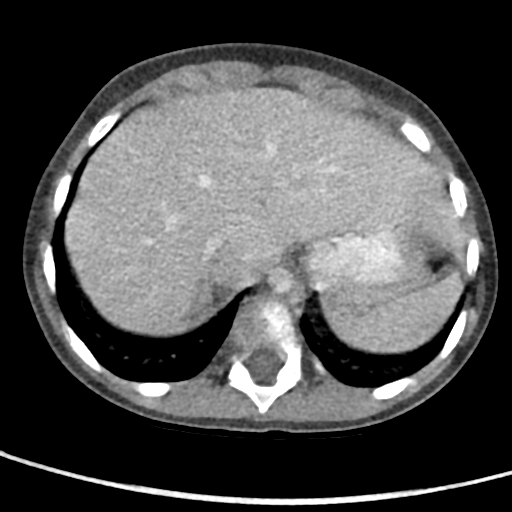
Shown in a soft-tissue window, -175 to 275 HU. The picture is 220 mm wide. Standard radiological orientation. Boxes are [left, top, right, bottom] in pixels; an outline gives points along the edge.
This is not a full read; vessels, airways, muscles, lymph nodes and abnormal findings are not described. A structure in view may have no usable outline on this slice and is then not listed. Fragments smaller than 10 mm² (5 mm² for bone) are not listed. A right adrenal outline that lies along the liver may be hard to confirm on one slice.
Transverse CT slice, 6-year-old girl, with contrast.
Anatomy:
Right lung: outline 60,223 60,242 57,248 63,255 64,270 68,273 82,316 88,322 89,330 95,338 121,362 134,366 157,366 185,356 215,332 228,307 234,303 235,312 231,324 205,365 190,377 169,381 128,379 105,366 68,322 60,303 54,258 55,236
Liver: outline 250,88 286,90 370,122 427,163 439,176 463,230 464,268 433,228 419,219 397,217 293,243 279,256 266,261 247,259 226,243 218,245 203,265 189,314 177,331 139,331 107,317 84,287 66,237 70,208 90,160 124,121 144,108 185,97
Spinal canal: [247, 348, 279, 377]
Stomach: outline 399,219 420,222 431,233 428,255 431,278 428,282 392,299 371,304 340,303 310,286 305,258 313,242
Left lung: outline 307,334 309,335 313,343 339,368 350,374 354,378 369,383 355,385 352,383 347,383 337,377 324,364 320,356 311,347 307,339
Spleen: outline 456,270 461,275 462,285 455,303 438,329 412,349 379,352 354,346 336,334 324,312 323,301 343,307 387,304 433,284
Bones: [43, 246, 54, 290]; [54, 175, 70, 212]; outline 66,327 73,332 90,352 98,364 100,368 99,370 94,369 87,364 73,349 67,337 68,331; [88, 113, 118, 145]; [136, 383, 169, 396]; outline 276,304 285,310 289,319 288,323 292,328 291,333 287,334 293,337 293,343 299,348 300,377 294,385 279,395 264,412 260,412 258,406 245,392 230,384 229,375 237,360 247,370 251,380 257,386 270,387 276,383 277,375 286,363 287,354 280,345 280,339 273,337 267,330 270,324 267,318 263,316 266,307 272,308; [373, 378, 414, 399]; [401, 122, 429, 151]; [440, 312, 465, 357]; [450, 174, 466, 216]; [467, 239, 478, 273]
Skin surface: outline 224,42 267,42 307,48 352,62 392,80 418,97 438,117 480,186 489,211 497,254 498,281 493,310 477,345 457,373 428,399 396,417 366,427 323,433 226,431 157,421 120,407 81,382 57,357 40,327 24,280 23,241 36,187 58,146 93,97 126,68 167,52